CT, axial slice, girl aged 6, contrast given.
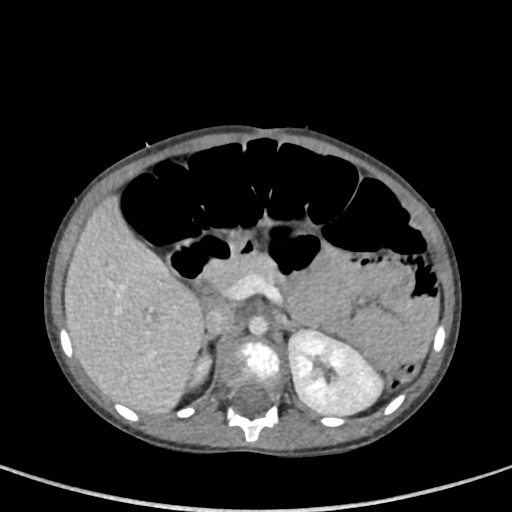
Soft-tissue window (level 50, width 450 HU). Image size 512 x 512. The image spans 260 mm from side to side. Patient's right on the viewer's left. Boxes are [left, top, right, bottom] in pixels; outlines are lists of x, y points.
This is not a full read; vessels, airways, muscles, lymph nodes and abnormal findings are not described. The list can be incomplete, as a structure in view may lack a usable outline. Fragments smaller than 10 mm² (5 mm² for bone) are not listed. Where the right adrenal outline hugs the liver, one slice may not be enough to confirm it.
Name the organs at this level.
Liver, large intestine, duodenum, right kidney, right adrenal gland, pancreas, spinal canal, stomach, small intestine, left adrenal gland and left kidney.
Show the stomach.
At [236, 236, 257, 255]; [266, 223, 296, 241]; 2.1 cm².
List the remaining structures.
- Liver: outline 116,191 119,194 119,212 126,226 196,297 201,309 202,332 197,352 176,403 164,413 130,408 101,389 80,364 68,330 64,294 76,244 94,211; 51.0 cm²
- Large intestine: outline 264,135 346,158 362,172 380,178 398,196 425,236 426,251 421,254 346,251 330,245 306,225 283,221 267,222 245,231 205,231 189,239 153,246 141,239 125,221 120,207 122,189 151,164 162,159 180,158 207,146; [385, 362, 419, 393]; 63.3 cm²
- Duodenum: outline 207,233 215,233 226,238 231,245 232,255 227,260 211,262 204,270 197,285 193,287 171,269 167,261 167,256 170,251 178,245; 5.4 cm²
- Right kidney: outline 206,350 211,355 211,366 209,374 203,385 198,390 190,392 186,388 188,379 197,358 202,352; 1.7 cm²
- Right adrenal gland: [201, 335, 215, 348]
- Pancreas: outline 260,254 267,257 275,270 277,278 272,283 262,274 258,272 252,272 244,275 229,287 220,290 204,277 204,274 208,268 215,263 229,262 236,257 250,257; 3.9 cm²
- Spinal canal: [233, 382, 269, 414]
- Small intestine: outline 303,232 311,233 331,248 346,253 424,256 432,261 439,280 438,315 432,341 422,360 400,361 383,371 343,339 291,318 278,271 266,248 271,243 282,242; 39.7 cm²
- Left adrenal gland: [283, 320, 302, 332]
- Left kidney: outline 302,329 315,330 344,342 379,373 383,387 372,404 359,412 338,416 317,411 301,400 294,387 287,348 292,335; 15.4 cm²
- Bones: [61, 332, 71, 354]; [117, 405, 136, 420]; [179, 408, 192, 417]; outline 272,408 274,408 276,411 277,420 271,426 263,427 260,430 257,437 252,441 249,441 246,438 244,431 239,426 232,425 230,423 228,416 228,413 231,410 237,415 250,421 253,421 262,418; [243, 343, 277, 377]; [323, 418, 341, 425]; [386, 396, 402, 413]; [434, 328, 443, 349]
- Skin surface: outline 212,126 245,126 259,130 302,128 335,138 395,172 427,202 440,220 453,248 461,289 455,348 444,375 430,396 409,418 377,441 346,452 308,457 173,451 140,441 103,419 83,401 62,372 46,330 44,278 50,248 66,212 95,177 119,160 166,138